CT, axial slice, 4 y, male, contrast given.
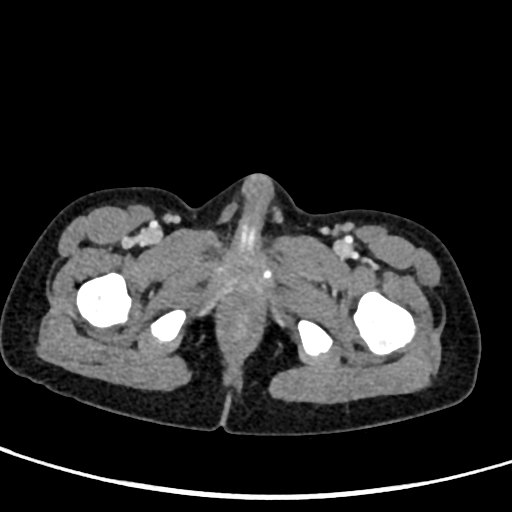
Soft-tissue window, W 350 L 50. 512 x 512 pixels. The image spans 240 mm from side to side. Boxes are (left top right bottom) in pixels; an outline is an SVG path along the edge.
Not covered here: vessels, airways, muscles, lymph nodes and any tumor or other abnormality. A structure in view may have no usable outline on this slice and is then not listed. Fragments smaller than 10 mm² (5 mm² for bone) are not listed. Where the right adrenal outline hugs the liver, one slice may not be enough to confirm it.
On this slice:
- Rectum: (227 308 252 344)
- Right proximal femur: (77 273 131 326)
- Left proximal femur: outline M369 292H375L402 308L413 319L414 332L411 338L405 344L392 351L386 353L374 352L362 337L354 320V314L360 300Z
- Other bones: (151 310 185 341); (264 271 270 277); (298 320 331 355)
- Skin surface: outline M251 175L274 180L306 209L315 212L351 209L388 212L416 222L441 241L463 278L477 317L481 340L475 383L458 405L426 419L365 433L312 439H249L222 433L174 431L105 415L54 395L1 365V300L40 234L64 207L91 192L135 186L158 188L190 202H200Z